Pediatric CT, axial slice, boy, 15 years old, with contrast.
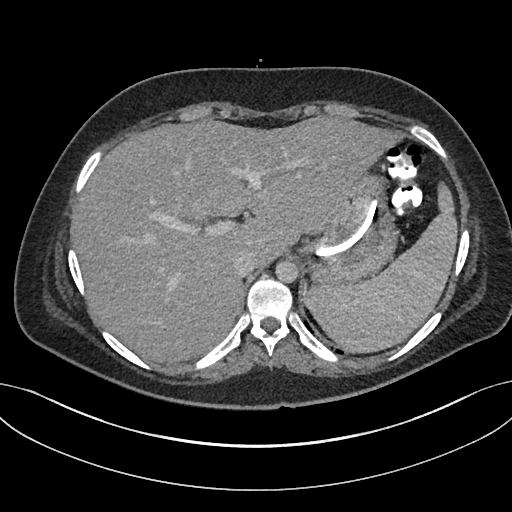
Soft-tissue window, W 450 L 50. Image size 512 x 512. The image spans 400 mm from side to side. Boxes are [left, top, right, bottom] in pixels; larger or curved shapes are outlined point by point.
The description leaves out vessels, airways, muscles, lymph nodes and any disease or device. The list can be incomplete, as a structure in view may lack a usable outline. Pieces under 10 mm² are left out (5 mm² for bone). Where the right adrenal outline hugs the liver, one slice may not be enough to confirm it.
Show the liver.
Outline 318,116 399,130 403,138 343,189 319,233 303,236 245,277 231,327 207,352 192,359 158,362 138,355 121,342 102,321 91,301 76,246 80,201 99,163 130,138 163,124 220,121 253,129 276,129.
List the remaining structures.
- Spinal canal: outline 266,318 273,318 277,321 277,326 273,331 269,331 262,327 263,320
- Spleen: outline 439,182 444,182 450,193 457,236 447,278 437,302 423,322 399,343 370,352 344,349 321,327 304,298 315,286 358,284 390,266 440,214
- Stomach: outline 362,175 386,180 385,198 397,227 393,254 378,273 362,281 316,283 306,267 309,247 322,236 342,194
- Large intestine: outline 411,142 421,145 424,149 425,160 417,169 416,175 416,181 422,192 422,200 415,210 405,216 399,216 395,213 394,206 391,202 391,195 396,189 397,184 390,177 388,172 386,153 395,146 403,149
- Bones: outline 70,251 72,251 75,254 77,259 83,282 83,293 79,290 70,271 68,263 68,256; outline 98,152 98,162 83,186 78,191 76,187 83,167 90,157; outline 104,332 114,337 147,367 143,367 130,361 116,351 106,341 103,335; outline 260,280 278,282 289,291 291,303 285,315 288,332 274,344 270,355 263,341 251,332 253,322 250,317 239,333 237,345 212,364 201,368 197,367 197,363 227,337 242,316 248,315 250,317 252,315 248,306 248,295 253,285 with a hole 266,315 272,315 281,322 281,327 275,332 276,337 264,338 262,336 265,332 259,324 260,320; outline 291,314 297,315 305,328 335,356 335,361 326,360 320,357 302,342 299,333 289,319; outline 437,313 440,314 439,320 433,329 426,336 404,353 393,359 390,359 406,345 429,319; outline 415,127 423,129 430,133 443,150 445,156 440,154 414,134 412,132 412,129; outline 465,231 467,232 469,241 467,254 460,270 456,274 456,260 460,240 462,234
- Skin surface: outline 307,66 360,68 393,76 429,95 460,125 479,153 510,216 510,321 490,337 382,389 332,403 258,411 197,407 150,397 49,353 25,334 14,308 14,279 26,226 63,151 102,105 133,84 168,72 196,68